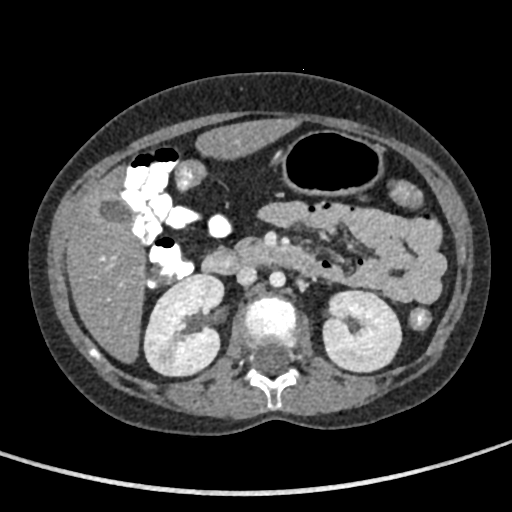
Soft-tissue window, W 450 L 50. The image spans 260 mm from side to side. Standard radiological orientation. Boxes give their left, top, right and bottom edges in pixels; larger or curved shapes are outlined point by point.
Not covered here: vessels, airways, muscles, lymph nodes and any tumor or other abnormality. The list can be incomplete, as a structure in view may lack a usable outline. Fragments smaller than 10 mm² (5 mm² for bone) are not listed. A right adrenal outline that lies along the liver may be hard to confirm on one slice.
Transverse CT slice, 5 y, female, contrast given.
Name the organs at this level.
Liver, gallbladder, small intestine, right kidney, large intestine, duodenum, pancreas, spinal canal, stomach and left kidney.
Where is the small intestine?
Outline (164, 146) (174, 146) (181, 154) (181, 159) (169, 172) (164, 188) (172, 199) (171, 203) (200, 212) (203, 217) (182, 228) (162, 223) (162, 231) (149, 246) (145, 247) (130, 229) (136, 221) (136, 212) (119, 195) (131, 158) (139, 152) (153, 152) (156, 148); outline (216, 213) (221, 213) (225, 215) (232, 227) (230, 234) (222, 238) (214, 238) (210, 236) (207, 230) (208, 219) (213, 214); outline (286, 201) (310, 204) (339, 202) (405, 217) (431, 210) (442, 227) (439, 252) (447, 262) (438, 297) (431, 304) (416, 300) (403, 302) (386, 297) (380, 289) (353, 288) (313, 276) (314, 265) (322, 258) (337, 263) (342, 273) (348, 276) (354, 272) (356, 259) (375, 258) (376, 255) (341, 223) (312, 228) (298, 222) (282, 228) (256, 216) (261, 207).
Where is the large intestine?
Outline (165, 234) (175, 238) (181, 249) (181, 254) (193, 263) (194, 269) (191, 273) (179, 278) (169, 285) (151, 288) (146, 284) (149, 251) (154, 240); outline (187, 159) (195, 159) (200, 161) (205, 167) (206, 176) (199, 183) (181, 192) (178, 190) (175, 183) (174, 168) (178, 163); outline (394, 178) (406, 180) (415, 185) (423, 194) (424, 204) (420, 208) (414, 210) (407, 209) (398, 204) (389, 195) (385, 187) (386, 182); outline (417, 307) (422, 307) (431, 314) (431, 321) (422, 330) (413, 329) (409, 325) (407, 320) (411, 310).
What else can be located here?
- Liver: outline (118, 166) (125, 168) (118, 194) (100, 197) (95, 203) (94, 213) (110, 226) (129, 230) (145, 254) (137, 356) (131, 363) (112, 355) (90, 332) (78, 312) (67, 268) (68, 241) (76, 215) (95, 185); outline (262, 119) (302, 119) (302, 121) (261, 149) (240, 158) (215, 159) (206, 156) (196, 147) (197, 137) (204, 132)
- Gallbladder: outline (106, 196) (114, 196) (128, 204) (134, 212) (135, 220) (126, 226) (113, 225) (102, 220) (96, 214) (95, 208) (97, 202) (101, 198)
- Right kidney: outline (198, 273) (209, 274) (221, 282) (222, 298) (211, 308) (200, 308) (187, 315) (182, 320) (185, 325) (179, 333) (188, 335) (201, 330) (215, 330) (220, 339) (219, 349) (205, 367) (194, 373) (185, 376) (164, 375) (152, 368) (146, 359) (146, 327) (162, 295) (176, 282)
- Duodenum: outline (266, 245) (291, 246) (304, 251) (313, 259) (310, 272) (305, 273) (291, 267) (275, 264) (265, 264) (258, 267) (246, 264) (236, 273) (232, 274) (220, 274) (216, 271) (205, 272) (201, 269) (204, 258) (220, 248) (229, 248) (240, 258) (251, 258) (258, 257) (263, 247)
- Pancreas: outline (248, 237) (257, 237) (261, 239) (261, 251) (259, 254) (254, 256) (240, 256) (235, 252) (234, 246) (237, 242)
- Spinal canal: outline (272, 343) (278, 344) (284, 348) (287, 354) (287, 363) (279, 371) (273, 373) (266, 373) (258, 368) (255, 357) (257, 352) (262, 347)
- Stomach: outline (319, 130) (342, 132) (374, 145) (384, 163) (377, 181) (364, 191) (345, 195) (309, 195) (291, 188) (282, 174) (284, 154) (296, 139)
- Left kidney: outline (342, 291) (371, 292) (394, 312) (399, 322) (401, 340) (394, 356) (385, 366) (372, 371) (357, 372) (339, 367) (329, 357) (324, 344) (323, 326) (332, 315) (329, 308) (331, 298)
- Skeleton: outline (263, 298) (277, 298) (289, 303) (293, 308) (295, 318) (294, 326) (289, 330) (290, 336) (286, 340) (275, 334) (264, 334) (260, 336) (256, 333) (251, 333) (252, 330) (247, 325) (246, 321) (249, 307) (256, 301); outline (252, 369) (272, 382) (291, 369) (296, 371) (297, 375) (295, 377) (295, 383) (287, 385) (279, 394) (279, 401) (281, 404) (279, 408) (267, 408) (268, 397) (265, 392) (259, 387) (252, 385) (250, 383) (250, 379) (247, 376)
- Outer skin contour: outline (245, 72) (311, 74) (349, 84) (381, 98) (415, 120) (448, 151) (479, 199) (489, 234) (491, 259) (483, 318) (471, 348) (452, 377) (433, 395) (410, 409) (366, 427) (343, 431) (273, 421) (220, 437) (163, 435) (131, 427) (98, 408) (71, 383) (48, 349) (30, 293) (28, 249) (36, 213) (57, 174) (96, 131) (136, 102) (189, 81)